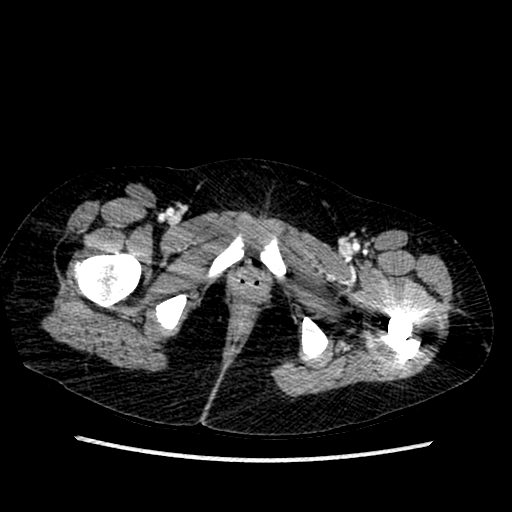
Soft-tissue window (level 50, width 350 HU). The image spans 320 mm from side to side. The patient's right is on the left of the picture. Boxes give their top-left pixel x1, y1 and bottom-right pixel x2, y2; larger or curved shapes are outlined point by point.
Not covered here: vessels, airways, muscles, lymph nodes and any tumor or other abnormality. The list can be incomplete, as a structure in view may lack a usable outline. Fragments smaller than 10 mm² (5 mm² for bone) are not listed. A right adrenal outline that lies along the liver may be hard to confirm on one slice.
Transverse CT slice, 10 y, girl, with intravenous and oral contrast.
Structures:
[{"structure": "rectum", "location": ["x1=239 y1=293 x2=252 y2=311"]},
{"structure": "right proximal femur", "location": ["outline [120, 254, 131, 256, 139, 263, 140, 271, 137, 283, 128, 294, 109, 305, 104, 306, 96, 303, 87, 297, 78, 285, 74, 267, 77, 262, 89, 257]"]},
{"structure": "other bones", "location": ["x1=156 y1=294 x2=186 y2=329", "outline [237, 237, 241, 239, 243, 244, 241, 247, 243, 255, 219, 273, 211, 276, 209, 273, 214, 260]", "outline [273, 239, 275, 239, 276, 241, 279, 254, 285, 266, 285, 272, 280, 276, 271, 271, 262, 261, 260, 256, 261, 253, 265, 250, 265, 247]", "x1=302 y1=317 x2=327 y2=359", "outline [396, 314, 403, 314, 409, 318, 411, 332, 407, 339, 416, 340, 419, 343, 415, 354, 407, 359, 400, 357, 400, 354, 383, 338, 388, 335, 388, 324, 392, 317]"]},
{"structure": "skin surface", "location": ["outline [231, 158, 274, 160, 309, 170, 354, 194, 424, 218, 448, 233, 475, 265, 491, 305, 493, 337, 489, 353, 479, 370, 468, 381, 446, 393, 366, 423, 310, 435, 240, 435, 202, 427, 161, 425, 122, 415, 88, 401, 30, 369, 20, 354, 1, 297, 0, 255, 31, 210, 64, 182, 92, 170, 142, 165, 184, 168]"]}]